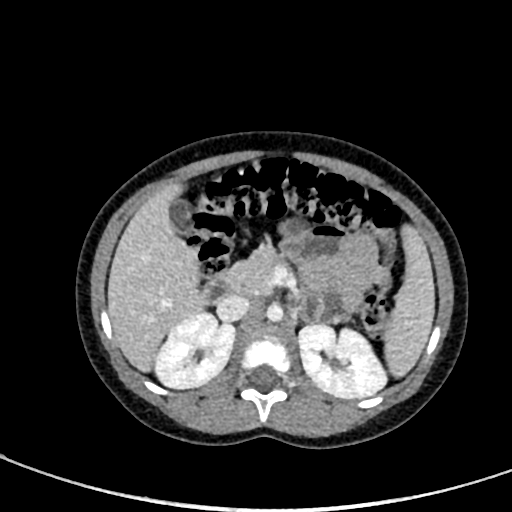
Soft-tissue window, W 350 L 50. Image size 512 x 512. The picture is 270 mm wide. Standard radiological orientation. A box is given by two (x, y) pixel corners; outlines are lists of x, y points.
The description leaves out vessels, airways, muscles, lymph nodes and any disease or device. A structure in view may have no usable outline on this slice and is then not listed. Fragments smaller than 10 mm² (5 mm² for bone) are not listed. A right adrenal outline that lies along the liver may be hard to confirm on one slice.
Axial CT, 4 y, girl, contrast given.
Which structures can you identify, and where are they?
Liver: outline (177, 182) (183, 189) (167, 204) (165, 216) (173, 234) (195, 255) (198, 297) (205, 308) (181, 319) (165, 335) (151, 371) (145, 372) (127, 359) (116, 339) (108, 307) (110, 273) (117, 245) (133, 216) (153, 195)
Right kidney: outline (202, 312) (211, 314) (218, 324) (231, 324) (235, 328) (229, 360) (215, 377) (203, 385) (184, 389) (167, 387) (158, 379) (154, 370) (158, 351) (179, 323) (193, 314)
Gallbladder: (167, 198)-(193, 231)
Large intestine: outline (266, 158) (311, 162) (387, 195) (401, 212) (392, 267) (390, 269) (383, 264) (380, 246) (367, 232) (317, 222) (293, 211) (277, 219) (261, 215) (240, 221) (229, 265) (200, 284) (196, 252) (179, 237) (192, 220) (192, 196) (196, 184) (220, 170); (361, 291)-(393, 338)
Duodenum: (201, 268)-(232, 305)
Pancreas: (230, 246)-(279, 296)
Spinal canal: (251, 366)-(277, 392)
Small intestine: outline (291, 216) (302, 216) (317, 224) (329, 224) (345, 232) (359, 232) (370, 237) (379, 248) (382, 266) (390, 273) (390, 289) (366, 291) (347, 323) (303, 322) (297, 273) (278, 247) (281, 238) (276, 230) (277, 224)
Left kidney: outline (308, 325) (327, 325) (336, 335) (342, 328) (360, 333) (385, 372) (384, 386) (372, 395) (351, 399) (335, 397) (318, 386) (307, 374) (299, 349) (300, 331)
Spleen: outline (405, 223) (415, 228) (427, 250) (434, 288) (434, 316) (427, 341) (416, 363) (404, 375) (394, 377) (386, 363) (385, 334) (393, 319) (396, 296) (405, 278) (406, 253) (400, 238) (400, 226)
Bones: (102, 313)-(111, 337); (145, 382)-(166, 393); outline (247, 389) (253, 389) (260, 394) (264, 395) (274, 390) (280, 390) (286, 394) (286, 397) (283, 400) (274, 402) (270, 406) (265, 420) (262, 421) (256, 404) (250, 399) (244, 399) (241, 395) (241, 393); (244, 341)-(288, 371); (359, 397)-(381, 407); (427, 328)-(439, 353)
Skin surface: outline (257, 130) (321, 134) (378, 154) (423, 189) (448, 221) (459, 243) (468, 292) (467, 323) (459, 355) (443, 384) (419, 411) (395, 429) (373, 439) (333, 449) (310, 449) (272, 439) (254, 439) (223, 446) (198, 446) (176, 441) (135, 418) (100, 379) (84, 349) (76, 316) (76, 272) (85, 236) (101, 207) (134, 174) (172, 150) (211, 136)